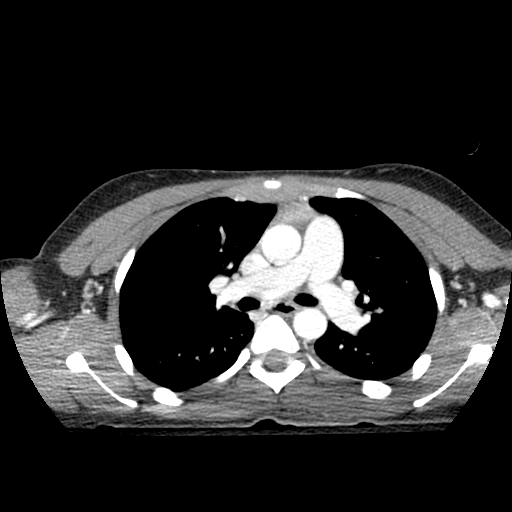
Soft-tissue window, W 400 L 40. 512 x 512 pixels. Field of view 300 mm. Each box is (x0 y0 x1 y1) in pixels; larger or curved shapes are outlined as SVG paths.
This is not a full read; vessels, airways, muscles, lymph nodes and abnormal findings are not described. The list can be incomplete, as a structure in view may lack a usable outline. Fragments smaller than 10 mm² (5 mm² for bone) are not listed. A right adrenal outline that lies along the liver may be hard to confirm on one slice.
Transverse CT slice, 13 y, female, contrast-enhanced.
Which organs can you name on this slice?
Spinal canal, right lung, left lung, thymus and esophagus.
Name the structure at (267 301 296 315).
Esophagus.
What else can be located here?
Spinal canal: (265 349 288 369)
Right lung: outline M217 198L269 204L275 208L258 239L238 263L235 264L233 259L222 262L221 268L207 282L215 311L226 307L242 312L253 329L227 368L196 385L175 389L152 380L134 363L124 344L120 295L136 255L148 240L184 209Z with a hole M220 224L227 233L221 253L217 250V227Z; (239 298 257 310)
Left lung: outline M315 198H351L366 202L398 229L423 261L435 301V319L425 346L406 369L395 375L357 377L335 367L316 350V343L331 325L354 339L372 321V316L382 314L384 309L379 305L372 307L370 289H361L353 277H346L342 272L346 256L344 230L333 215L312 204Z with a hole M342 337L346 338V343L339 350L337 345Z
Thymus: outline M292 202H300L305 204L314 210L318 215L304 219L296 223H278L269 227L270 223L278 212L279 205Z
Skeleton: outline M76 351L81 353L88 367L108 388L121 398L134 401L136 405L132 407L117 399L102 387L88 372H71L66 365L65 361L69 355Z; outline M132 249L134 251L133 258L117 291L115 288V279L118 268L124 257Z; outline M117 345H120L126 351L131 360V375L124 370L118 361L115 354V346Z; (153 388 181 406); outline M245 349L249 351V357L247 360L232 375L222 381H219V376L236 362L242 351Z; outline M289 358L300 361L304 365V368L295 377L282 386L277 392L250 372V366L255 360L261 361L260 365L267 373L283 372L289 365Z; (251 315 298 353); (264 180 280 188); (336 188 360 197); (363 381 390 398); (412 354 430 379); outline M475 343L490 344V355L487 358L486 362H474L467 366L448 386L438 394L422 405L415 406L414 402L416 400L435 392L456 374L466 361L472 345Z; outline M431 268L439 275L443 287L444 306L441 310L438 306V302L430 279Z
Outer skin contour: outline M382 162L414 164L442 174L510 233V289L494 353L468 399L444 427L70 428L46 403L28 373L12 335L1 289L0 263L5 258L35 254L70 211L97 186L121 174L146 169H352Z